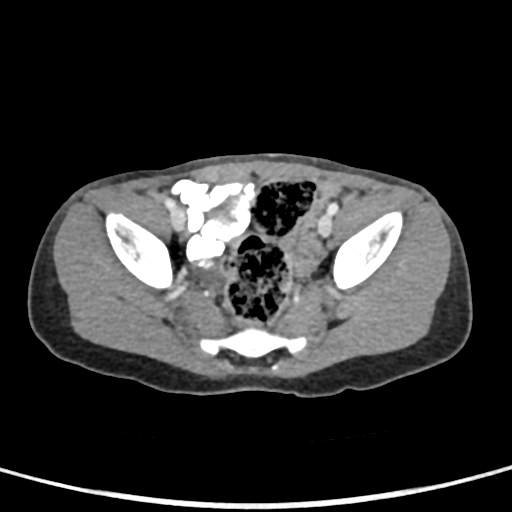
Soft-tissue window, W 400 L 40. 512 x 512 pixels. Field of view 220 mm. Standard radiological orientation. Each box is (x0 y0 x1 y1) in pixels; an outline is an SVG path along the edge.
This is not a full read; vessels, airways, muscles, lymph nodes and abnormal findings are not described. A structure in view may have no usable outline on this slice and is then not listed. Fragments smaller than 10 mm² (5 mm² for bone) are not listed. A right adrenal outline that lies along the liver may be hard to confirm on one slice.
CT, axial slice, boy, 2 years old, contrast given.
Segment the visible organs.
Small intestine: outline M181 179L209 185L252 182L255 186L248 211L247 227L240 235L225 243L223 252L214 259V266L209 270L198 267L187 256L189 240L201 229L193 232L188 229L189 206L171 192L173 185Z. Urinary bladder at (204 201 230 219). The rectum is at outline M250 232L279 242L292 262L289 301L268 330L260 327L238 328L232 324L224 300L226 280L219 273L222 256L229 254L232 245Z. Large intestine: outline M276 179L311 180L319 188V203L316 209L286 239L270 237L250 229V210L260 185Z. Bones: outline M111 213L121 214L152 234L165 246L172 276L168 286L161 288L151 286L138 278L124 265L116 254L107 233L106 220Z; outline M249 329L259 330L271 336H277L288 340L302 337L305 339V344L301 349L295 352L290 351L286 345H282L257 356H248L223 345H220L217 348V351L213 354L204 350L201 346L202 340H223Z; outline M392 212L400 214L401 227L395 244L387 257L359 283L348 288L339 287L334 279L333 268L340 247L352 236Z. Skin surface at outline M254 153L324 158L397 176L428 191L450 217L465 251L472 320L460 349L431 368L384 385L303 397L259 391L211 395L163 391L80 367L57 356L43 344L29 319L28 284L44 231L67 198L90 182L123 172L162 168L211 156Z.